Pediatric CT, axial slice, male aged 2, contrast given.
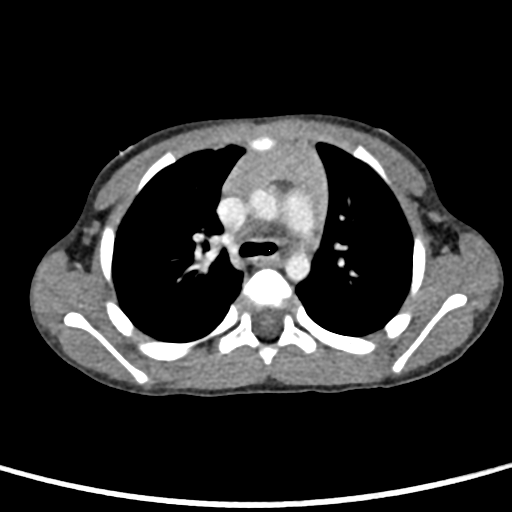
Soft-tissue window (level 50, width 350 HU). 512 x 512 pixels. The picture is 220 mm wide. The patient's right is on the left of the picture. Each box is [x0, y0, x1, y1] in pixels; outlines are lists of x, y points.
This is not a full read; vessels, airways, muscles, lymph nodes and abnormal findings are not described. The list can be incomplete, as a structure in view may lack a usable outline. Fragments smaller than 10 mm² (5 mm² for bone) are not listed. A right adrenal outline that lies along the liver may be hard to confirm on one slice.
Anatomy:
Spinal canal at [253, 311, 281, 338]. The right lung is at outline 229,146 240,148 242,153 219,190 215,215 221,230 210,233 202,227 191,235 193,254 183,273 205,275 224,252 231,266 241,273 239,291 221,320 205,335 189,341 159,339 139,328 120,304 113,275 118,230 138,195 159,172 196,152 215,152; 31.0 cm². Left lung at outline 321,144 332,146 361,162 381,180 395,200 411,236 411,275 403,300 380,327 360,335 337,333 323,327 308,314 298,295 299,286 312,277 314,263 322,249 330,208 328,172 318,150 with a hole 348,194 352,198 351,213 356,218 353,232 348,229 348,222 337,219 339,213 347,212 345,198 with a hole 336,239 350,245 344,256 348,265 363,276 355,281 358,288 350,286 345,273 335,268 335,255 330,248; 24.5 cm². The thymus is at outline 296,141 305,142 314,150 323,169 326,205 323,224 318,233 316,233 314,207 309,192 287,180 255,187 242,197 222,193 230,175 246,155; 7.6 cm². Esophagus: [254, 257, 279, 268]. The bones are at outline 71,312 75,312 81,315 130,365 142,372 147,379 143,382 139,382 133,374 90,332 80,327 67,325 64,321 64,318 67,314; [100, 228, 113, 279]; [107, 303, 132, 335]; outline 168,153 173,156 174,160 159,169 140,188 138,188 142,178 147,171 157,161; [140, 342, 194, 360]; [211, 306, 237, 335]; outline 245,313 250,318 251,332 257,340 258,344 255,346 242,344 231,349 228,352 221,352 219,348 221,339 239,326 241,322 241,317; [244, 269, 291, 305]; [252, 138, 272, 149]; [260, 347, 276, 363]; outline 286,316 289,316 291,318 293,325 297,329 309,336 313,340 315,343 315,348 313,351 306,352 295,343 279,345 278,342 284,330 284,320; outline 300,306 303,308 306,315 315,324 324,330 341,336 359,338 368,341 373,344 373,348 367,353 357,354 336,348 321,341 298,321 297,312; outline 359,147 366,151 379,164 385,177 368,162 354,154 354,152; [386, 314, 409, 337]; outline 454,294 464,295 466,297 465,303 463,305 448,310 441,316 432,326 425,337 408,356 400,370 395,371 393,369 393,366 398,359 409,349 418,338 425,327 439,311 445,301; [412, 239, 424, 292]. Skin surface: outline 300,113 351,118 376,126 401,140 423,162 447,207 491,246 501,267 501,295 487,326 463,354 428,376 390,387 337,392 156,396 103,384 70,365 48,345 38,331 30,309 32,278 43,256 78,217 99,173 117,154 152,133 178,124.